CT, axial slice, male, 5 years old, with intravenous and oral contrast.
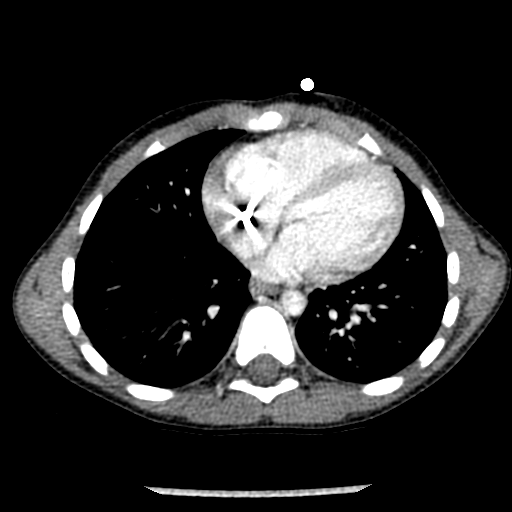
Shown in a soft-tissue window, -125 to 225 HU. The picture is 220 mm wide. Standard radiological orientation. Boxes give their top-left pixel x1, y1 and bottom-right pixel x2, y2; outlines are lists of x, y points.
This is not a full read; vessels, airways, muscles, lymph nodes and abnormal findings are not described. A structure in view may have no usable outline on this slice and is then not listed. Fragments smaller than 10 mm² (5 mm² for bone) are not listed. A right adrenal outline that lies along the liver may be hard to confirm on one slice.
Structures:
The vertebral canal is at x1=248 y1=355 x2=280 y2=384. Right lung at outline [229, 127, 242, 133, 211, 166, 203, 185, 202, 200, 217, 238, 250, 274, 251, 303, 229, 350, 208, 375, 173, 388, 138, 383, 113, 369, 81, 327, 73, 305, 75, 261, 80, 244, 105, 196, 134, 166, 185, 136, 210, 128]. Left lung: outline [407, 182, 425, 202, 445, 253, 446, 301, 439, 325, 420, 353, 398, 370, 372, 380, 338, 377, 321, 369, 306, 356, 298, 343, 296, 326, 314, 292, 354, 279, 370, 269, 389, 249, 404, 220, 404, 185] with a hole [355, 304, 365, 308, 358, 314, 359, 319, 342, 335, 334, 333, 333, 327, 340, 327, 347, 320, 347, 312] with a hole [330, 308, 339, 314, 335, 324, 327, 316]. Heart: outline [303, 129, 323, 130, 362, 148, 390, 168, 403, 197, 399, 225, 381, 256, 368, 268, 329, 283, 282, 281, 254, 273, 217, 237, 203, 202, 208, 170, 222, 153, 246, 142, 255, 143]. Esophagus at x1=262 y1=282 x2=282 y2=295. The bone is at x1=61 y1=258 x2=74 y2=291; x1=62 y1=303 x2=79 y2=335; x1=79 y1=195 x2=101 y2=233; x1=81 y1=344 x2=106 y2=374; x1=128 y1=385 x2=172 y2=401; x1=146 y1=141 x2=163 y2=155; outline [288, 378, 296, 381, 297, 385, 292, 389, 278, 393, 268, 402, 262, 401, 256, 396, 240, 389, 234, 389, 230, 387, 230, 385, 234, 381, 243, 380, 253, 386, 268, 388, 274, 387, 283, 380]; x1=236 y1=306 x2=293 y2=365; x1=248 y1=111 x2=281 y2=129; x1=358 y1=134 x2=380 y2=153; x1=363 y1=377 x2=402 y2=395; x1=420 y1=338 x2=444 y2=366; x1=423 y1=188 x2=443 y2=226; x1=443 y1=297 x2=458 y2=326; x1=447 y1=252 x2=459 y2=283. Body surface (skin): outline [296, 89, 317, 89, 350, 99, 395, 126, 424, 153, 462, 206, 510, 252, 510, 294, 462, 358, 437, 381, 396, 408, 366, 421, 327, 429, 201, 430, 157, 423, 79, 387, 46, 363, 18, 327, 13, 310, 14, 289, 24, 266, 56, 226, 103, 156, 145, 122, 179, 106, 211, 99, 264, 98].